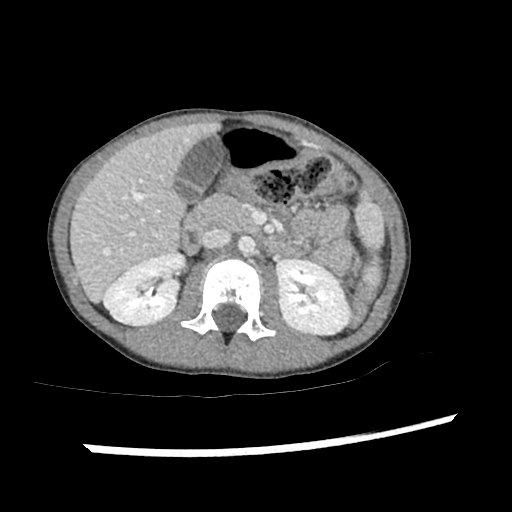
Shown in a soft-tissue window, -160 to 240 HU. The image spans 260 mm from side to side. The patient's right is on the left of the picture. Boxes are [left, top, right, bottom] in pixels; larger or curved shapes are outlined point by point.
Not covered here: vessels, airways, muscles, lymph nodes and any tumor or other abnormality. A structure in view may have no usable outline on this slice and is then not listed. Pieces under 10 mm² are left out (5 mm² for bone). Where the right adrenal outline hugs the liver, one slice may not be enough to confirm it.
CT, axial slice, 5 y, female, IV contrast given.
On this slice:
[{"structure": "liver", "location": ["outline 210,122 217,122 217,127 187,149 171,178 172,192 186,206 180,221 178,247 130,264 110,282 100,301 92,303 80,282 71,252 73,207 80,192 101,165 126,144 172,126"]},
{"structure": "right kidney", "location": ["outline 173,252 185,257 185,263 177,274 179,284 173,311 157,322 141,326 122,323 115,319 103,302 104,293 115,279 138,262"]},
{"structure": "gallbladder", "location": ["[172, 135, 223, 204]"]},
{"structure": "duodenum", "location": ["[181, 198, 208, 256]"]},
{"structure": "pancreas", "location": ["[206, 192, 261, 234]"]},
{"structure": "vertebral canal", "location": ["[212, 302, 247, 332]"]},
{"structure": "small bowel", "location": ["outline 226,124 253,125 273,130 293,141 300,152 295,156 265,163 254,168 228,166 225,163 224,150 216,135 216,131 220,126", "outline 333,204 342,204 348,209 348,236 362,257 357,281 349,291 324,264 300,256 276,253 266,255 255,238 260,233 284,233 283,224 267,211 269,208 288,208 294,215 303,208 327,208"]},
{"structure": "large bowel", "location": ["outline 313,148 331,154 357,179 357,185 351,193 336,190 327,195 303,198 290,205 277,207 250,203 217,186 226,169 257,169 300,156", "outline 360,279 367,286 373,288 381,286 381,289 370,305 367,314 360,325 352,330 348,329 348,326 352,322 354,316 348,296 355,289"]},
{"structure": "left kidney", "location": ["outline 283,258 302,258 328,269 345,294 352,313 351,321 332,335 306,333 290,326 282,315 278,296 276,264"]},
{"structure": "spleen", "location": ["[353, 184, 384, 286]"]},
{"structure": "bone", "location": ["outline 230,259 240,260 255,270 260,291 259,320 265,328 275,332 273,335 252,340 245,332 239,332 239,328 248,319 248,312 234,301 220,302 212,308 211,316 217,329 209,329 202,334 181,324 183,321 193,320 200,313 203,286 208,270 214,264"]},
{"structure": "body surface (skin)", "location": ["outline 189,108 274,111 297,116 354,149 391,185 408,225 409,269 403,293 390,321 363,350 328,369 278,379 177,373 148,367 126,357 87,328 68,307 56,283 48,251 50,214 65,180 84,158 128,128 165,112"]}]